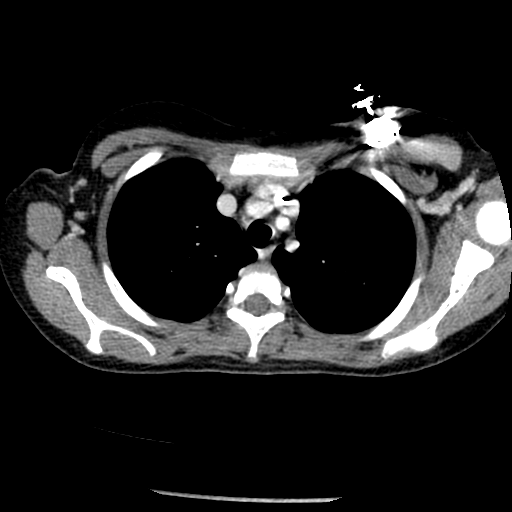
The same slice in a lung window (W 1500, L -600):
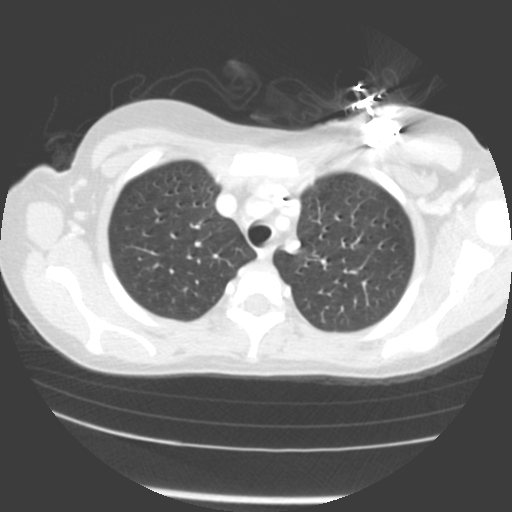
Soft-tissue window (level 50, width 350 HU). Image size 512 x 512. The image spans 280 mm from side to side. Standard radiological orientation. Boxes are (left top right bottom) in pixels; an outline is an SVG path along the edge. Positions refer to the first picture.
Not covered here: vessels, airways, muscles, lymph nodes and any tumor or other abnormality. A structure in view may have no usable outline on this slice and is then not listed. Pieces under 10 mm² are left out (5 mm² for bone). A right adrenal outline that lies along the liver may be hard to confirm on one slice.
Transverse CT slice, female aged 8, with intravenous and oral contrast.
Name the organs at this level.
Right lung, spinal canal, esophagus and left lung.
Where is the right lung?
Outline M184 159L199 162L221 187L215 199V209L235 222L256 254L252 261L237 270L219 300L191 321L161 317L137 303L117 277L108 248L110 215L124 185L151 168Z; about 49.5 cm² on this slice.
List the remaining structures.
Spinal canal: outline M254 294L262 295L268 301L266 309L259 314L251 313L246 305V300L251 295Z
Esophagus: (258 243 276 260)
Left lung: outline M332 172H352L386 190L409 218L415 242L413 269L403 294L382 319L357 331H323L310 323L296 307L291 288L272 262L278 248L290 254L298 251L300 240L296 225L302 206L300 195L316 179Z; about 48.9 cm² on this slice
Skeleton: outline M50 266L64 267L74 275L78 283L83 304L97 318L111 326L122 328L143 337L151 344L154 349V353L151 354L146 347L133 336L114 329H102L99 332L98 342L101 348L100 352L97 353L89 349L87 347L91 336L89 324L74 303L67 288L60 282L49 278L46 275V270Z; outline M105 267L109 269L127 296L153 322V325H148L137 320L125 311L119 304L106 281L104 273Z; outline M154 152L160 155L156 161L138 173L127 178L125 177L130 168L137 161L147 154Z; outline M232 308L241 310L255 317H260L267 314L278 312L283 314V319L281 321L275 323L263 333L256 344V350L253 356L249 355L250 348L252 346V341L249 334L241 325L230 318L227 314L228 311Z; outline M258 153H268L279 155L282 157L293 158L295 160L297 175L281 176L262 173L235 174L230 172V168L237 155Z; outline M254 273L268 274L276 278L280 286V303L276 304L272 302L263 293L255 290L251 294H248L240 302H235L233 300L238 288V284L241 279L244 276H248Z; outline M417 280H419L417 285V293L407 313L399 323L389 332L384 333L379 337L370 338L369 336L391 314L400 303L410 286Z; outline M373 169L387 176L399 188L404 198L403 201L395 196L375 178L372 174Z; outline M465 240L484 249L493 257L490 266L475 275L465 293L437 323L434 330L436 338L434 344L423 350H417L407 345L394 354L384 357L382 352L389 340L403 335L427 321L448 298L451 278L455 273V266Z; outline M500 201L505 205L504 206L506 208L509 234L508 239L506 241L496 244L486 241L479 234L476 220L480 209L485 204L489 202Z
Outer skin contour: outline M146 101L178 102L233 124L283 131L309 130L385 106L440 116L459 124L491 158L510 208V300L500 320L478 342L446 361L418 371L383 377L216 372L129 374L94 369L75 361L38 331L1 279V213L11 192L28 175L40 169L66 167L100 120L120 108Z